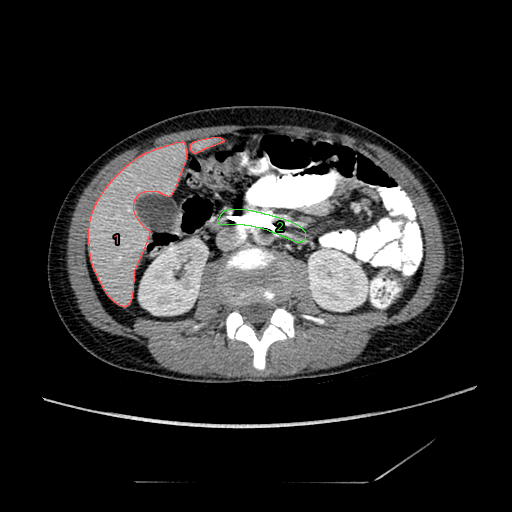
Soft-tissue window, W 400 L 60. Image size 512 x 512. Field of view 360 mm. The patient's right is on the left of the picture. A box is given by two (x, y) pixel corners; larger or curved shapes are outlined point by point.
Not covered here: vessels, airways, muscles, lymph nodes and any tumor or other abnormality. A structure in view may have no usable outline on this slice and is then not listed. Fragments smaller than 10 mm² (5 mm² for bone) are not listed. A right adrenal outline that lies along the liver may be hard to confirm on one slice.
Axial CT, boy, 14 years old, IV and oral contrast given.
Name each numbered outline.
1: liver
2: duodenum
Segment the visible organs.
[{"structure": "liver", "location": ["outline (181, 141) (185, 144) (186, 159) (172, 194) (167, 196) (157, 191) (145, 191) (134, 200) (134, 213) (150, 232) (134, 270) (132, 298) (126, 306) (119, 305) (103, 289) (90, 260) (88, 228) (92, 210) (106, 186) (131, 161) (151, 150)", "outline (211, 137) (220, 137) (224, 141) (207, 147) (196, 153) (193, 153) (190, 150) (190, 144) (192, 142)"]},
{"structure": "gallbladder", "location": ["outline (150, 193) (166, 196) (175, 203) (179, 211) (179, 223) (175, 230) (167, 232) (157, 231) (149, 228) (140, 220) (135, 209) (136, 201) (140, 196)"]},
{"structure": "right kidney", "location": ["outline (189, 237) (199, 238) (208, 248) (195, 302) (183, 313) (171, 316) (153, 315) (137, 301) (140, 280) (158, 255) (173, 244)"]},
{"structure": "large intestine", "location": ["outline (224, 150) (230, 151) (236, 163) (248, 174) (246, 184) (235, 193) (214, 200) (215, 216) (200, 233) (184, 237) (151, 259) (146, 259) (144, 256) (146, 245) (154, 232) (172, 234) (179, 227) (182, 215) (180, 203) (191, 193) (182, 179) (188, 162) (192, 158)", "outline (385, 267) (394, 268) (400, 274) (403, 281) (403, 289) (396, 300) (389, 307) (383, 310) (378, 310) (373, 307) (370, 303) (370, 283) (372, 278) (381, 269)"]},
{"structure": "duodenum", "location": ["outline (227, 209) (247, 209) (291, 221) (299, 225) (305, 231) (305, 239) (300, 242) (296, 242) (259, 227) (243, 224) (219, 224) (217, 219) (220, 214)"]},
{"structure": "small intestine", "location": ["outline (267, 132) (339, 142) (364, 152) (386, 170) (409, 198) (419, 223) (422, 257) (415, 271) (406, 276) (390, 264) (371, 266) (341, 249) (317, 242) (318, 236) (327, 231) (341, 228) (362, 230) (374, 224) (381, 208) (371, 197) (345, 196) (320, 217) (242, 205) (239, 199) (250, 184) (251, 175) (236, 159) (231, 144) (240, 138)"]},
{"structure": "left kidney", "location": ["outline (323, 248) (342, 253) (357, 263) (364, 271) (367, 277) (368, 292) (366, 298) (357, 307) (340, 312) (325, 309) (316, 302) (309, 281) (308, 259) (314, 252)"]},
{"structure": "bones", "location": ["outline (277, 309) (283, 309) (291, 315) (293, 318) (294, 334) (292, 337) (286, 334) (285, 339) (272, 342) (265, 353) (265, 365) (262, 369) (259, 369) (253, 364) (254, 356) (253, 350) (250, 346) (242, 340) (238, 340) (235, 337) (232, 339) (228, 336) (226, 321) (231, 313) (237, 312) (241, 316) (243, 323) (249, 326) (253, 330) (257, 339) (260, 340) (263, 333) (271, 323) (270, 319) (273, 313)", "outline (242, 250) (252, 254) (267, 254) (269, 256) (272, 256) (272, 258) (268, 257) (266, 259) (268, 260) (266, 262) (266, 265) (248, 269) (242, 269) (234, 265) (228, 266) (228, 262) (232, 257)", "(264, 291)-(273, 298)", "(305, 316)-(323, 323)"]},
{"structure": "skin surface", "location": ["outline (228, 106) (289, 106) (339, 116) (391, 141) (426, 171) (451, 209) (463, 252) (463, 276) (457, 300) (443, 325) (428, 341) (403, 357) (325, 377) (258, 383) (199, 383) (120, 369) (92, 355) (70, 334) (50, 293) (48, 252) (56, 218) (74, 183) (99, 156) (128, 136) (180, 114)"]}]